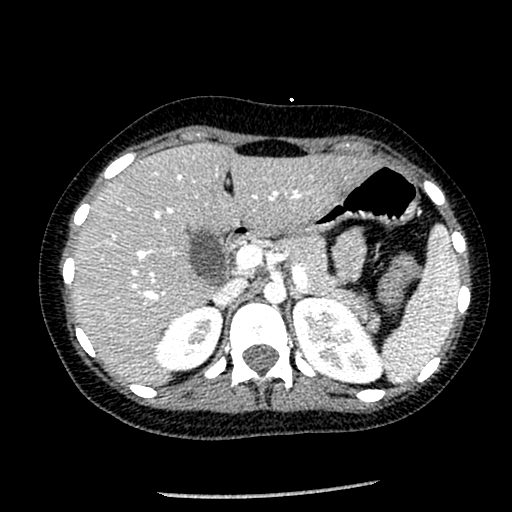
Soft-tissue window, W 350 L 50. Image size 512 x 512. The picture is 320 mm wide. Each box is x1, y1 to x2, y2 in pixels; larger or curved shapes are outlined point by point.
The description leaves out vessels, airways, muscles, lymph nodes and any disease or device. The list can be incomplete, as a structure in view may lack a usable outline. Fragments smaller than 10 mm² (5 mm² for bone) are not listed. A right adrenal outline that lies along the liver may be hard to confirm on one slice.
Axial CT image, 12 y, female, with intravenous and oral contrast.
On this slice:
| Structure | Location |
|---|---|
| Liver | outline [208, 140, 224, 144, 247, 157, 287, 158, 313, 152, 339, 152, 375, 156, 387, 161, 370, 171, 316, 217, 295, 229, 271, 234, 240, 223, 220, 235, 205, 227, 194, 227, 188, 241, 188, 263, 194, 276, 212, 291, 211, 296, 206, 302, 173, 318, 155, 342, 151, 360, 169, 373, 165, 383, 152, 386, 120, 381, 100, 360, 74, 315, 75, 253, 90, 207, 103, 186, 129, 165, 163, 150]; 132.1 cm² |
| Right kidney | outline [201, 306, 213, 306, 223, 317, 221, 332, 211, 355, 201, 365, 187, 371, 172, 371, 158, 365, 153, 358, 153, 352, 168, 326, 181, 315]; 12.6 cm² |
| Gallbladder | x1=189 y1=229 x2=228 y2=288; 7.0 cm² |
| Duodenum | outline [242, 224, 259, 231, 261, 235, 257, 238, 245, 239, 238, 242, 228, 252, 225, 246, 226, 238, 234, 228]; 2.0 cm² |
| Spinal canal | x1=242 y1=343 x2=279 y2=373 |
| Pancreas | outline [299, 232, 317, 233, 325, 239, 327, 246, 326, 264, 331, 280, 337, 288, 359, 292, 373, 303, 381, 318, 379, 329, 375, 335, 369, 332, 354, 309, 347, 303, 333, 297, 312, 294, 305, 268, 291, 261, 286, 254, 272, 250, 274, 241]; 12.4 cm² |
| Left kidney | outline [306, 297, 331, 298, 347, 305, 355, 313, 381, 360, 382, 374, 377, 379, 367, 383, 345, 383, 321, 374, 309, 364, 298, 342, 292, 319, 295, 304]; 21.8 cm² |
| Stomach | outline [385, 164, 395, 164, 400, 167, 419, 190, 419, 206, 408, 221, 401, 225, 390, 226, 367, 217, 351, 217, 321, 231, 302, 230, 366, 176]; 16.2 cm² |
| Small intestine | x1=330 y1=224 x2=367 y2=286; 7.0 cm² |
| Large intestine | outline [401, 250, 405, 250, 411, 254, 422, 266, 422, 270, 419, 277, 414, 279, 410, 284, 400, 305, 394, 309, 390, 309, 379, 304, 375, 296, 375, 289, 379, 279, 387, 271, 391, 259]; 6.6 cm² |
| Spleen | outline [435, 223, 441, 223, 446, 228, 458, 265, 459, 293, 453, 322, 439, 351, 412, 378, 394, 384, 385, 371, 384, 343, 399, 325, 406, 305, 420, 282, 430, 231]; 25.5 cm² |
| Bones | x1=63 y1=258 x2=74 y2=283; x1=74 y1=204 x2=89 y2=225; outline [76, 328, 80, 328, 86, 336, 91, 344, 95, 355, 90, 355, 82, 347, 76, 335]; outline [126, 154, 133, 155, 132, 161, 113, 176, 109, 178, 105, 177, 104, 173, 106, 169, 114, 161]; x1=130 y1=384 x2=156 y2=398; x1=205 y1=357 x2=225 y2=378; outline [252, 303, 275, 306, 281, 317, 288, 338, 286, 345, 289, 348, 288, 363, 292, 374, 291, 385, 287, 388, 282, 378, 266, 376, 279, 357, 277, 350, 266, 343, 255, 343, 242, 352, 244, 362, 257, 374, 257, 377, 251, 377, 232, 385, 231, 376, 234, 364, 230, 353, 232, 349, 229, 338, 231, 324, 236, 313, 242, 307]; x1=296 y1=352 x2=314 y2=376; x1=357 y1=389 x2=384 y2=402; outline [435, 357, 439, 358, 437, 367, 428, 377, 419, 381, 417, 378, 420, 372]; outline [427, 181, 437, 187, 442, 193, 444, 201, 441, 204, 437, 204, 425, 190, 424, 183]; x1=451 y1=232 x2=465 y2=252; x1=457 y1=286 x2=469 y2=312 |
| Skin surface | outline [244, 95, 272, 104, 350, 106, 388, 119, 439, 164, 475, 213, 487, 248, 490, 274, 489, 304, 483, 328, 472, 351, 449, 382, 428, 403, 403, 419, 351, 433, 264, 435, 218, 441, 168, 437, 128, 425, 99, 408, 77, 387, 58, 356, 40, 307, 38, 264, 48, 220, 67, 186, 105, 144, 151, 110, 194, 96] |